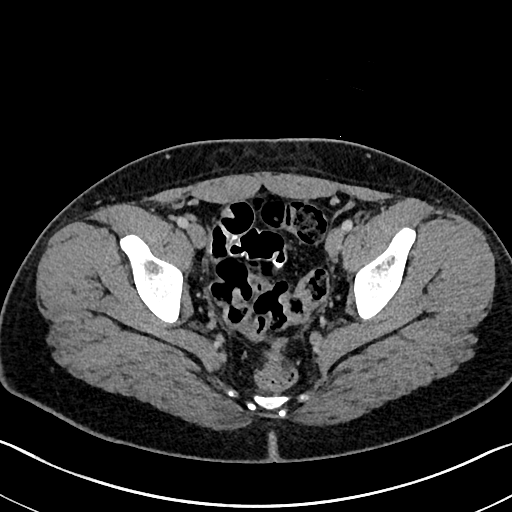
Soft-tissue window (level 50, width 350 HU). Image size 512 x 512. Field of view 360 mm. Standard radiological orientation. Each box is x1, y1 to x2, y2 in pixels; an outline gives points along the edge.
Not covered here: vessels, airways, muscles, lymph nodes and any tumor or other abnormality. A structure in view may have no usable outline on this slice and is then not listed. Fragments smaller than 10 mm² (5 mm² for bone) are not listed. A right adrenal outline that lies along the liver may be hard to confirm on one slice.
Pediatric CT, axial slice, male, 13 years old, with contrast.
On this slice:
| Structure | Location |
|---|---|
| Small intestine | outline [260, 192, 263, 192, 267, 198, 261, 203, 253, 226, 257, 229, 272, 229, 284, 235, 287, 260, 283, 266, 278, 268, 269, 259, 259, 257, 246, 259, 231, 255, 212, 261, 209, 256, 207, 238, 222, 208, 229, 202, 245, 200]; 17.8 cm² |
| Large intestine | outline [227, 257, 270, 261, 285, 275, 291, 288, 310, 269, 323, 266, 330, 276, 329, 296, 303, 324, 271, 332, 258, 342, 250, 341, 226, 327, 222, 310, 209, 290, 210, 282, 216, 278, 213, 271, 215, 263]; x1=258 y1=198 x2=329 y2=245; 46.3 cm² |
| Rectum | x1=253 y1=336 x2=298 y2=394; 9.7 cm² |
| Bones | outline [129, 235, 138, 237, 155, 257, 171, 264, 181, 273, 179, 312, 174, 321, 168, 322, 159, 318, 139, 295, 134, 282, 130, 259, 120, 244, 120, 241]; x1=255 y1=396 x2=285 y2=407; outline [404, 228, 412, 230, 415, 233, 415, 238, 407, 254, 399, 286, 377, 313, 371, 317, 363, 318, 358, 312, 354, 294, 356, 275, 362, 268, 382, 254, 395, 235] |
| Skin surface | outline [234, 138, 329, 138, 354, 142, 420, 168, 468, 202, 511, 255, 510, 386, 470, 413, 415, 437, 360, 453, 290, 463, 200, 461, 111, 443, 76, 429, 1, 387, 1, 300, 22, 261, 51, 220, 93, 184, 138, 158, 189, 142] |